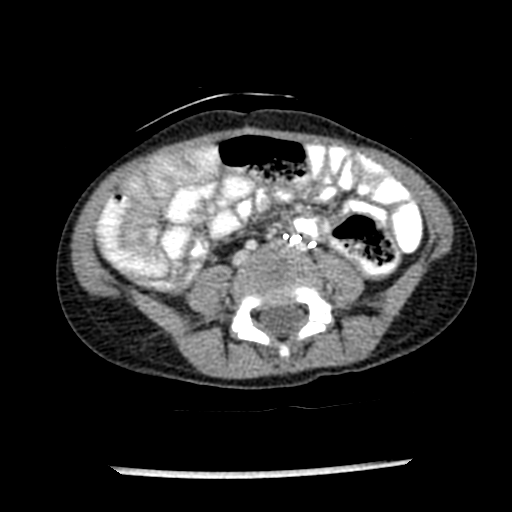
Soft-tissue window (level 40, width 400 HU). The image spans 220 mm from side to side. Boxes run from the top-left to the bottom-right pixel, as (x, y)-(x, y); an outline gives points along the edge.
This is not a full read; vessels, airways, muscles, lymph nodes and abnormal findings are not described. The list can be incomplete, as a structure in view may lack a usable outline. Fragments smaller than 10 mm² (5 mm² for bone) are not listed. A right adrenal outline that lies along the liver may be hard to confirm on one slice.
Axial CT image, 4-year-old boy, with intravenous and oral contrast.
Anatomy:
[{"structure": "small bowel", "location": ["outline (308, 143) (348, 150) (396, 177) (412, 197) (421, 216) (422, 230) (416, 246) (411, 251) (403, 251) (379, 214) (359, 209) (335, 219) (322, 242) (295, 230) (297, 216) (335, 216) (347, 199) (371, 205) (377, 203) (355, 191) (338, 193) (325, 204) (294, 201) (256, 214) (236, 232) (209, 245) (200, 270) (191, 285) (182, 292) (159, 291) (142, 285) (111, 263) (97, 244) (96, 225) (106, 200) (129, 172) (149, 158) (191, 145) (209, 144) (225, 172) (244, 174) (267, 187) (301, 191) (309, 189) (314, 180) (314, 164)"]},
{"structure": "large bowel", "location": ["outline (252, 132) (302, 141) (307, 148) (311, 163) (310, 182) (303, 188) (293, 189) (282, 184) (266, 183) (249, 173) (227, 170) (220, 161) (215, 144) (229, 135)", "outline (355, 211) (377, 216) (387, 227) (397, 245) (400, 260) (391, 271) (381, 277) (374, 279) (367, 277) (354, 260) (329, 245) (328, 239) (333, 225) (344, 215)"]},
{"structure": "bone", "location": ["outline (248, 296) (253, 296) (260, 300) (258, 305) (249, 310) (249, 316) (252, 325) (263, 332) (268, 337) (269, 341) (266, 344) (252, 340) (242, 339) (238, 337) (237, 333) (232, 329) (234, 318) (240, 308) (242, 301)", "(280, 346)-(288, 355)", "outline (301, 287) (306, 287) (310, 289) (312, 288) (330, 306) (329, 313) (331, 316) (330, 321) (324, 325) (324, 330) (302, 338) (299, 336) (299, 332) (309, 321) (309, 307) (306, 303) (298, 301) (296, 299) (297, 296) (293, 292) (296, 288)"]},
{"structure": "body surface (skin)", "location": ["outline (266, 107) (305, 110) (334, 120) (397, 151) (447, 192) (463, 214) (475, 245) (475, 277) (462, 309) (437, 336) (399, 358) (363, 371) (285, 388) (228, 389) (165, 379) (120, 367) (95, 353) (69, 324) (56, 283) (60, 238) (77, 200) (111, 163) (179, 118) (214, 108)"]}]